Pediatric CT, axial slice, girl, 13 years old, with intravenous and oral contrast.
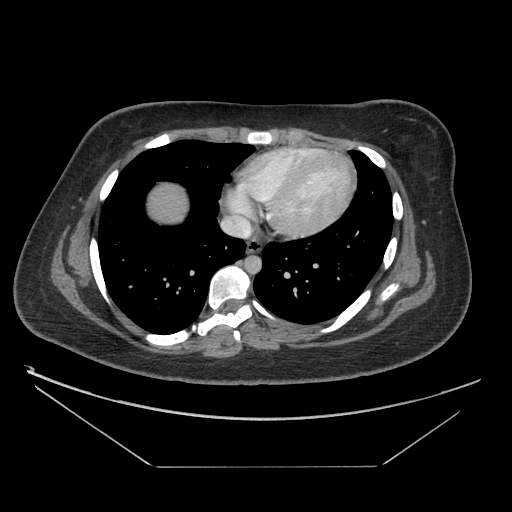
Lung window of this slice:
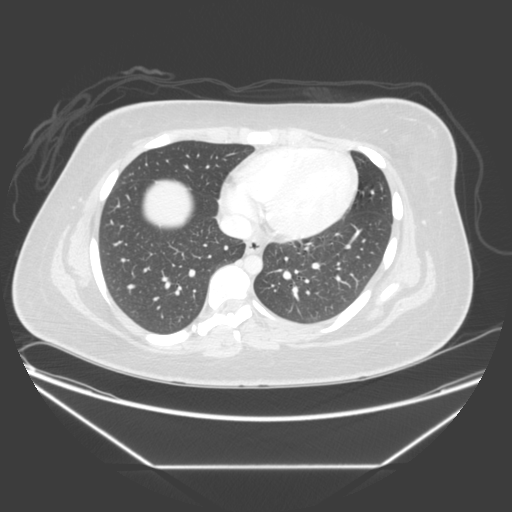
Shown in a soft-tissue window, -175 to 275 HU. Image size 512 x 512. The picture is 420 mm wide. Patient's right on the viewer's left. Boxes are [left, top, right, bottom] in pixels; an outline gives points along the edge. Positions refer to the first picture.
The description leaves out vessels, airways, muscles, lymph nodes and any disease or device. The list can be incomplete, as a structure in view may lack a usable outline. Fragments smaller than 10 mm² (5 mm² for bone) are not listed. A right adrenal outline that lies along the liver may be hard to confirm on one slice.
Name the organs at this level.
Spinal canal, right lung, left lung, heart, esophagus, left breast and liver.
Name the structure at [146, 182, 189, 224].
Liver.
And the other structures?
Spinal canal: [225, 298, 240, 310]
Right lung: outline 180,140 248,144 253,147 253,151 229,172 223,182 215,216 220,230 242,240 245,250 241,257 213,273 203,306 186,327 172,333 154,333 133,321 108,291 100,263 98,228 102,207 124,168 142,152 with a hole 161,179 178,181 188,189 192,210 180,226 158,226 143,212 147,190 with a hole 164,276 170,283 168,288 162,279
Left lung: outline 353,150 364,154 382,171 391,192 393,222 381,262 362,291 336,315 314,323 298,323 280,317 267,308 254,292 254,279 262,269 262,252 271,242 291,242 313,236 341,218 358,188 358,172 350,154 with a hole 285,271 291,275 287,280 283,276 with a hole 294,286 298,288 297,298 291,291
Heart: outline 288,145 334,150 350,158 355,169 356,187 345,209 330,224 300,238 279,237 265,223 257,225 247,238 226,233 220,226 220,204 223,188 234,182 231,172 259,151
Esophagus: [247, 238, 263, 253]
Left breast: outline 383,100 423,108 447,130 453,149 453,172 446,183 415,185 404,178 382,147 334,133 318,120 320,113 336,106
Skeleton: outline 92,240 95,241 97,246 99,267 101,270 105,295 107,299 103,296 100,291 92,270 90,260 90,244; outline 114,171 117,171 115,181 107,195 102,199 100,198 100,191 102,186 108,176; outline 164,134 166,134 168,137 169,141 167,143 155,147 146,147 146,144; [147, 331, 187, 346]; outline 245,305 249,307 251,315 235,327 231,327 225,324 218,324 210,328 204,335 201,335 198,332 198,325 210,318 214,314 217,313 225,316 229,313 235,314 242,306; [209, 266, 249, 309]; [233, 330, 239, 340]; [248, 132, 271, 143]; outline 255,301 270,316 260,312 253,303; outline 366,291 369,292 369,297 367,301 353,316 336,329 325,332 322,331 330,327 339,316; outline 360,146 369,148 379,154 382,157 385,164 382,167 377,165 359,148; [382, 284, 397, 299]; [384, 238, 396, 267]; [393, 193, 402, 218]
Outer skin contour: outline 376,99 404,100 430,111 447,129 455,153 453,193 469,253 471,294 463,319 453,334 422,359 378,375 333,383 210,387 176,380 159,381 111,369 42,339 20,319 14,304 13,286 26,238 79,142 102,117 126,106 170,100 351,104